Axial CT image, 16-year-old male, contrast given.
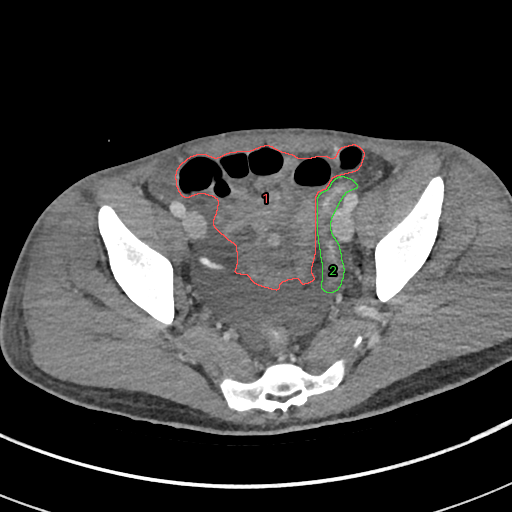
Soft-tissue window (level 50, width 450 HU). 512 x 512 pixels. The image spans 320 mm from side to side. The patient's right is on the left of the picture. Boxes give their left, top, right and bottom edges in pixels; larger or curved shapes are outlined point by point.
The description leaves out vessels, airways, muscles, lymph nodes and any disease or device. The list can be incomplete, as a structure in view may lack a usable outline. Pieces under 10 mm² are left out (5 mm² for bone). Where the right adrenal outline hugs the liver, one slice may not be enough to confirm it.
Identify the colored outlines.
1: small bowel
2: large bowel
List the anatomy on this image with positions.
- Small bowel: outline (352, 144) (364, 152) (359, 168) (333, 177) (315, 197) (315, 254) (311, 267) (314, 279) (304, 284) (297, 278) (288, 279) (276, 290) (254, 283) (246, 274) (236, 273) (236, 246) (213, 225) (217, 199) (204, 193) (184, 197) (176, 186) (177, 168) (196, 154) (216, 158) (229, 152) (269, 145) (298, 158) (333, 158) (341, 147); area 58.4 cm²
- Rectum: left=263, top=324, right=289, bottom=355; area 2.5 cm²
- Large bowel: outline (339, 176) (352, 179) (357, 184) (357, 187) (345, 193) (331, 218) (330, 229) (339, 245) (344, 272) (338, 289) (333, 292) (326, 292) (321, 288) (322, 263) (317, 235) (317, 197); area 9.3 cm²
- Bone: outline (104, 205) (109, 206) (140, 241) (171, 264) (174, 304) (171, 323) (162, 323) (132, 301) (114, 277) (108, 251) (98, 226) (98, 213); outline (340, 360) (343, 374) (334, 388) (310, 395) (301, 405) (290, 404) (285, 411) (279, 407) (271, 412) (261, 408) (239, 411) (228, 405) (220, 385) (226, 379) (243, 384) (252, 383) (258, 380) (269, 367) (277, 364) (291, 364) (312, 376) (319, 376) with a hole (297, 389) (302, 392) (283, 403) (267, 400) (264, 396) (267, 392) (285, 395); outline (435, 177) (440, 177) (443, 182) (443, 199) (434, 242) (419, 269) (397, 293) (382, 301) (376, 293) (375, 248) (413, 209)
- Body surface (skin): outline (254, 128) (320, 128) (377, 138) (434, 140) (458, 146) (487, 166) (511, 193) (510, 363) (460, 387) (387, 413) (262, 437) (212, 435) (87, 409) (64, 401) (20, 376) (1, 356) (1, 300) (28, 234) (50, 204) (73, 184) (100, 170) (196, 138)